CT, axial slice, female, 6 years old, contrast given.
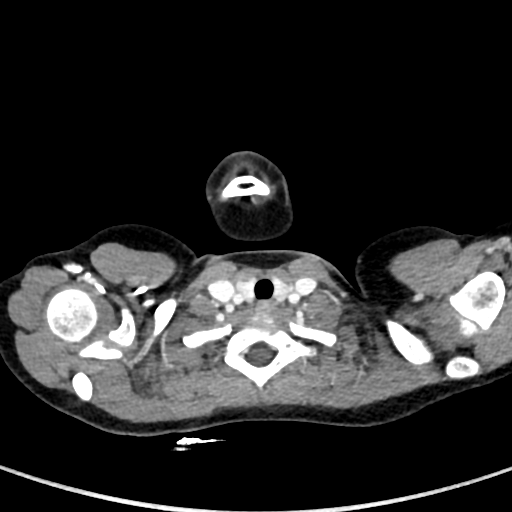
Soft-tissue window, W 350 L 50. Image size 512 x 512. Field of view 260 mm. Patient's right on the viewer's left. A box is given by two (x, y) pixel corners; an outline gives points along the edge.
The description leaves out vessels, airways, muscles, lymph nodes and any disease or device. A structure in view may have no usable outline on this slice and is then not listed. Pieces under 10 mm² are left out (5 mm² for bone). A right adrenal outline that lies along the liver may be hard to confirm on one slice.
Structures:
- Spinal canal: (244, 341)-(275, 366)
- Esophagus: (254, 301)-(276, 313)
- Bones: (47, 289)-(96, 341); (72, 372)-(92, 399); outline (97, 341) (101, 341) (102, 346) (106, 349) (118, 350) (121, 353) (121, 355) (116, 358) (103, 359) (92, 356) (82, 356) (80, 354) (80, 352) (83, 349); (96, 284)-(104, 293); outline (123, 310) (127, 310) (134, 323) (135, 333) (129, 345) (122, 345) (110, 339) (108, 336) (111, 331) (116, 330) (121, 325); outline (170, 299) (172, 299) (175, 302) (173, 313) (164, 327) (158, 333) (154, 334) (155, 311) (162, 303); outline (228, 324) (231, 327) (229, 333) (215, 339) (209, 339) (195, 347) (188, 347) (183, 341) (185, 336) (189, 336) (199, 331) (220, 328); (222, 175)-(269, 197); outline (252, 328) (268, 332) (271, 336) (278, 331) (282, 331) (294, 341) (308, 348) (310, 350) (309, 354) (300, 355) (287, 363) (259, 386) (245, 374) (227, 364) (224, 359) (228, 351) (227, 347) (230, 339) (238, 332) with a hole (260, 339) (275, 346) (278, 349) (278, 354) (267, 366) (257, 368) (247, 363) (238, 353); outline (290, 323) (298, 327) (310, 328) (333, 334) (335, 336) (335, 341) (331, 345) (327, 345) (315, 339) (297, 335) (291, 330); outline (390, 321) (400, 325) (421, 342) (423, 347) (429, 354) (429, 359) (427, 361) (421, 363) (414, 363) (403, 355) (394, 343) (390, 334) (388, 326) (388, 322); (447, 358)-(477, 376); (450, 272)-(504, 335)
- Skin surface: outline (240, 151) (254, 152) (267, 158) (285, 178) (292, 215) (283, 242) (343, 269) (351, 267) (375, 239) (397, 229) (433, 226) (453, 232) (475, 233) (510, 219) (510, 377) (456, 395) (403, 419) (376, 426) (247, 421) (222, 425) (192, 436) (141, 438) (107, 433) (59, 411) (33, 394) (1, 363) (1, 278) (40, 255) (68, 248) (101, 230) (122, 224) (158, 228) (201, 252) (225, 249) (229, 240) (210, 210) (206, 185) (217, 164)